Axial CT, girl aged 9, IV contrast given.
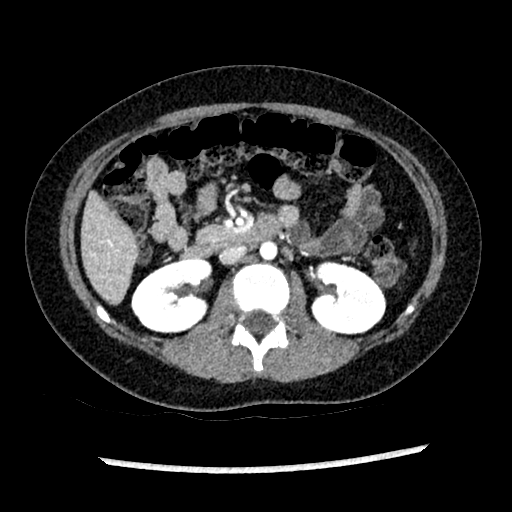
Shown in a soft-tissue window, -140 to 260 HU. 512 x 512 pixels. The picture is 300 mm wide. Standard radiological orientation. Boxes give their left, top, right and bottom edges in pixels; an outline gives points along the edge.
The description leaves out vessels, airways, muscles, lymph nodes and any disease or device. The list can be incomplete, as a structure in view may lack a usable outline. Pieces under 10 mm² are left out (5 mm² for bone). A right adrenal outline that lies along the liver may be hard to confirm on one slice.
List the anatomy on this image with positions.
| Organ or tissue | Where |
|---|---|
| Liver | outline (90, 190) (99, 195) (132, 235) (137, 246) (127, 288) (116, 305) (106, 301) (91, 284) (82, 259) (81, 230) (85, 203) |
| Large intestine | outline (269, 110) (310, 121) (321, 120) (335, 130) (369, 138) (377, 153) (373, 171) (358, 182) (350, 182) (331, 170) (307, 175) (278, 157) (260, 151) (249, 157) (242, 155) (233, 165) (204, 163) (200, 175) (191, 180) (166, 153) (160, 151) (147, 157) (144, 163) (149, 210) (143, 233) (151, 244) (152, 257) (147, 264) (139, 265) (136, 262) (139, 247) (134, 235) (109, 207) (102, 192) (103, 175) (115, 165) (120, 149) (142, 135) (158, 134) (212, 114) (230, 112) (254, 118); left=365, top=233, right=407, bottom=288 |
| Right kidney | outline (183, 260) (204, 260) (211, 267) (209, 276) (201, 280) (199, 285) (185, 283) (173, 290) (179, 297) (195, 296) (204, 300) (207, 303) (205, 314) (197, 323) (183, 331) (161, 332) (151, 329) (140, 321) (132, 308) (134, 291) (151, 273) (167, 264) |
| Small intestine | left=146, top=157, right=188, bottom=251; left=195, top=180, right=218, bottom=217; left=247, top=153, right=302, bottom=200; outline (355, 184) (373, 184) (381, 195) (380, 203) (384, 213) (382, 223) (368, 233) (368, 239) (358, 250) (344, 255) (324, 257) (308, 253) (287, 241) (283, 222) (277, 213) (281, 205) (296, 206) (299, 217) (307, 223) (311, 234) (316, 237) (325, 232) (341, 216) (338, 210) (346, 205) (346, 190) |
| Duodenum | outline (260, 213) (270, 213) (279, 219) (281, 228) (277, 236) (251, 245) (238, 245) (223, 249) (205, 257) (181, 257) (182, 253) (189, 247) (219, 242) (235, 234) (248, 230) |
| Pancreas | left=196, top=224, right=234, bottom=243 |
| Spinal canal | left=248, top=311, right=271, bottom=333 |
| Left kidney | outline (323, 261) (355, 268) (369, 276) (380, 289) (385, 300) (385, 311) (372, 327) (360, 333) (335, 332) (324, 327) (314, 318) (311, 306) (315, 298) (336, 293) (336, 286) (333, 283) (324, 284) (317, 277) (317, 267) |
| Spleen | left=409, top=238, right=417, bottom=255 |
| Bones | left=97, top=306, right=109, bottom=321; outline (280, 321) (284, 325) (285, 335) (288, 343) (285, 347) (270, 347) (261, 359) (261, 364) (263, 368) (257, 371) (254, 369) (253, 366) (253, 356) (251, 350) (240, 343) (237, 345) (232, 343) (236, 326) (238, 324) (241, 325) (259, 345) (262, 340) (274, 329); left=233, top=264, right=289, bottom=319; left=406, top=306, right=413, bottom=312 |
| Skin surface | outline (236, 64) (302, 68) (340, 78) (376, 94) (416, 121) (445, 150) (471, 192) (479, 218) (481, 255) (477, 280) (466, 310) (430, 357) (401, 381) (377, 395) (336, 405) (268, 404) (215, 412) (182, 411) (153, 405) (115, 386) (77, 356) (54, 331) (36, 299) (26, 263) (26, 216) (39, 177) (55, 153) (86, 123) (139, 90) (187, 72) |